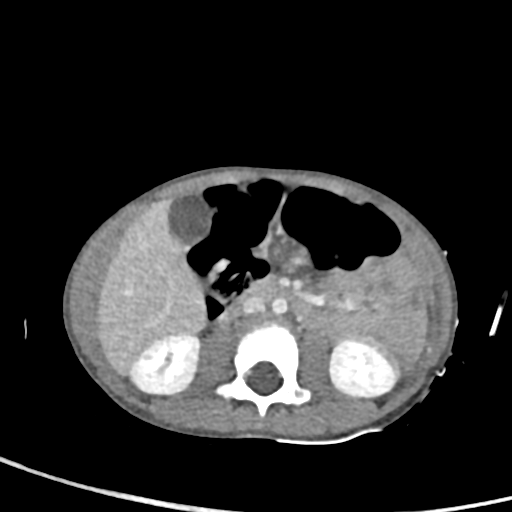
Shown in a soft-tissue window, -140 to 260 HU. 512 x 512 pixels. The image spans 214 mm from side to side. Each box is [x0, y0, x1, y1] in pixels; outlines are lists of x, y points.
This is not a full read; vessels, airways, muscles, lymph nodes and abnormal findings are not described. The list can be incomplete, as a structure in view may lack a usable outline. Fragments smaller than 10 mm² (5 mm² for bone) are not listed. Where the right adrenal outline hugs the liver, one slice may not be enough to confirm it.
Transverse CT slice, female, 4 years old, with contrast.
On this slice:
| Structure | Location |
|---|---|
| Spinal canal | [248, 363, 279, 393] |
| Liver | outline 169,198 165,211 166,229 199,285 205,325 194,333 171,332 152,339 133,359 127,374 122,376 110,365 100,347 95,317 98,297 111,258 128,226 148,206 |
| Gallbladder | [167, 193, 209, 245] |
| Duodenum | outline 271,283 286,288 307,302 320,317 317,325 312,328 307,327 303,321 303,318 292,309 284,297 276,297 268,305 256,296 249,297 241,305 241,312 238,317 232,320 225,320 223,318 225,312 242,295 258,286 |
| Small intestine | outline 405,245 411,250 419,268 428,306 427,336 418,353 393,352 380,340 362,333 344,335 331,345 314,330 322,314 329,310 353,313 358,309 358,304 351,299 315,291 311,284 315,276 357,272 393,258 |
| Large intestine | outline 256,176 308,183 374,202 396,221 403,233 403,245 391,257 357,270 324,274 310,267 306,255 293,240 279,234 273,239 269,251 273,268 271,275 238,295 210,326 200,281 183,257 183,251 210,229 210,211 198,190; [394, 353, 418, 382] |
| Right kidney | outline 174,334 192,335 200,339 198,363 193,379 186,388 178,393 154,394 143,391 130,379 129,372 133,363 153,341 |
| Left kidney | outline 356,335 380,343 397,362 399,378 393,388 386,393 376,397 358,397 338,390 332,383 329,374 332,349 341,339 |
| Bones | outline 273,324 286,329 295,341 297,347 295,379 301,389 309,392 309,398 301,403 273,402 261,415 253,401 232,396 226,397 219,393 218,389 230,384 238,375 234,360 242,339 257,329 with a hole 261,360 272,362 284,379 283,385 268,396 260,396 253,392 242,377 251,366 |
| Skin surface | outline 225,167 301,170 351,180 404,208 428,229 442,247 457,293 457,326 451,353 425,397 389,426 349,441 322,446 223,440 175,433 126,412 100,388 79,361 66,332 62,304 68,273 88,237 117,209 150,188 191,172 |